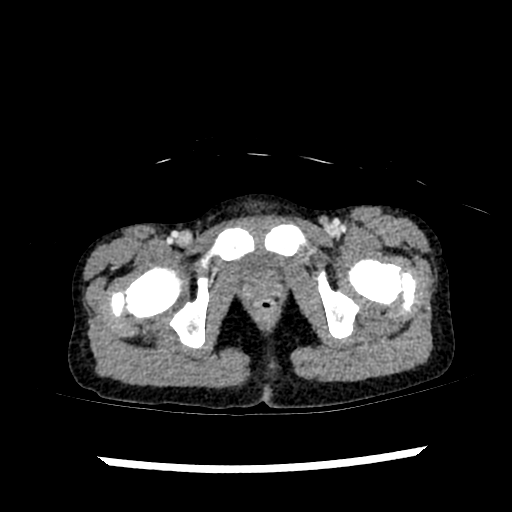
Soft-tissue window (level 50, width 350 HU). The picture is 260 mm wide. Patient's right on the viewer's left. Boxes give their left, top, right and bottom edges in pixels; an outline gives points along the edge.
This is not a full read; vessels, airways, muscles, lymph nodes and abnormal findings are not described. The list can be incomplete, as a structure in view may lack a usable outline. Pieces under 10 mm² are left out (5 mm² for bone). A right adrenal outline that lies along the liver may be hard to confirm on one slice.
Axial CT image, female, 5 years old, with intravenous contrast.
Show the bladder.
At left=241, top=250, right=279, bottom=279.
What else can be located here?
Rectum: left=253, top=295, right=276, bottom=323
Upper left femur: left=349, top=258, right=414, bottom=312
Remaining bones: left=111, top=268, right=180, bottom=317; outline (200, 278) (205, 278) (207, 280) (207, 291) (209, 297) (204, 323) (204, 342) (199, 347) (193, 348) (181, 341) (177, 332) (169, 323) (175, 314) (188, 302) (193, 302) (196, 299) (198, 292) (198, 280); left=210, top=228, right=254, bottom=260; left=264, top=224, right=305, bottom=256; outline (322, 272) (324, 273) (328, 285) (333, 291) (339, 291) (347, 296) (359, 308) (354, 316) (351, 333) (343, 338) (336, 338) (329, 331) (325, 309) (318, 290) (317, 279)
Body surface (skin): outline (248, 194) (279, 196) (318, 209) (382, 204) (405, 209) (420, 217) (439, 241) (449, 276) (453, 355) (445, 371) (431, 381) (395, 393) (306, 409) (143, 405) (106, 399) (80, 385) (70, 371) (68, 347) (73, 323) (72, 282) (76, 266) (87, 247) (117, 228) (189, 220) (225, 200)